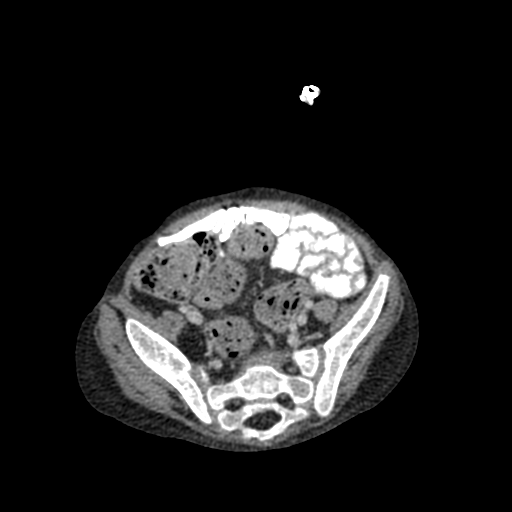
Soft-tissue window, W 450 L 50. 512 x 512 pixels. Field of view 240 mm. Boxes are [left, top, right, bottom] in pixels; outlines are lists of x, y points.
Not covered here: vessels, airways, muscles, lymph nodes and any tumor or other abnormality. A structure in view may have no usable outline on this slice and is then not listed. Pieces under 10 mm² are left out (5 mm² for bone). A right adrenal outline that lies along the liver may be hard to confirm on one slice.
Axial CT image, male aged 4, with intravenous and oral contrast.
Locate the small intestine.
Outline 240,206 294,215 313,211 332,221 351,237 359,249 367,280 365,286 355,295 335,299 316,293 303,276 281,268 272,269 269,261 277,239 267,226 259,223 237,224 226,241 223,257 219,255 218,235 210,230 196,230 180,241 163,245 157,243 158,238 172,237 220,209.
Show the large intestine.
Outline 239,225 261,225 270,231 274,242 267,255 244,262 247,275 241,295 234,302 217,309 206,309 192,302 181,303 148,295 133,286 134,271 142,259 155,249 187,240 196,232 215,234 217,254 224,258 228,252 228,240; [204, 314, 254, 363]; [253, 277, 313, 332].
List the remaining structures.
Skeleton: outline 129,319 139,322 164,338 186,358 190,365 188,373 202,395 207,413 211,419 210,422 207,423 199,418 180,392 149,367 136,353 126,332 126,323; outline 254,366 270,366 280,374 305,378 313,385 313,393 305,409 306,415 266,439 256,436 245,438 239,427 230,430 223,428 207,396 209,388 220,384 227,385 with a hole 281,391 291,395 296,405 293,410 283,409 274,401 275,395 with a hole 236,395 244,397 247,405 234,412 225,410 224,400 with a hole 272,407 280,412 282,418 269,430 258,432 241,425 253,410; [294, 348, 318, 376]; outline 380,274 388,277 380,311 369,331 348,358 337,385 331,408 327,414 322,415 314,406 314,397 316,387 325,370 326,352 323,346 354,316 369,295
Outer skin contour: outline 248,187 287,190 334,206 355,220 387,253 402,274 417,312 417,344 405,373 394,388 371,408 313,438 270,450 215,449 147,433 102,413 86,398 76,374 75,348 85,318 134,246 170,213 194,200